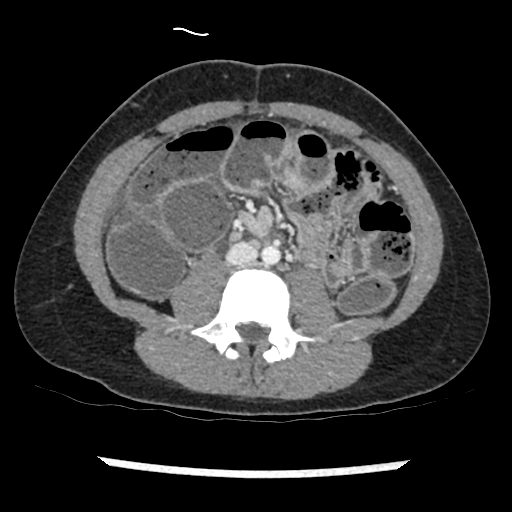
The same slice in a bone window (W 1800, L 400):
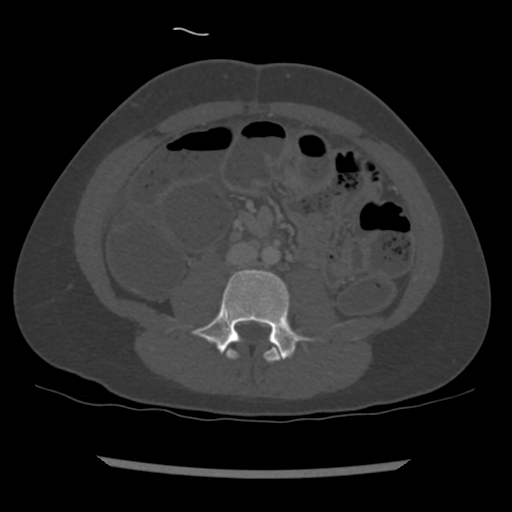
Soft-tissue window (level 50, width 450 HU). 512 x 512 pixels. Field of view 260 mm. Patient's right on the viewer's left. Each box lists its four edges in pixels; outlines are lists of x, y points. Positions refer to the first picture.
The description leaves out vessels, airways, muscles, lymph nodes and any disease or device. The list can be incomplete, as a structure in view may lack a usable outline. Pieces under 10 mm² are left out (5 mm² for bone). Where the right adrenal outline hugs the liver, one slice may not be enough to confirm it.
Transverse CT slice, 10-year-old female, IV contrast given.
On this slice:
Small intestine: outline (256, 118) (272, 120) (288, 128) (314, 129) (326, 138) (330, 147) (357, 149) (377, 164) (382, 174) (379, 199) (398, 202) (411, 222) (414, 258) (408, 271) (397, 277) (376, 272) (354, 273) (345, 276) (335, 289) (329, 289) (324, 283) (322, 268) (316, 263) (302, 263) (298, 257) (298, 227) (283, 210) (283, 203) (293, 195) (293, 191) (276, 178) (268, 182) (265, 196) (240, 190) (227, 192) (224, 204) (233, 216) (229, 230) (196, 252) (187, 250) (176, 240) (156, 210) (128, 198) (126, 183) (130, 175) (171, 138) (207, 126) with a hole (352, 213) (358, 215) (358, 241) (343, 240) (346, 256) (340, 260) (327, 250) (327, 242) (332, 233) (341, 228) (343, 216)
Large intestine: outline (132, 205) (156, 213) (184, 254) (183, 277) (174, 294) (166, 301) (151, 301) (132, 293) (112, 273) (106, 230) (121, 210); left=337, top=276, right=397, bottom=314
Bones: outline (244, 269) (265, 270) (285, 285) (289, 294) (289, 326) (296, 333) (313, 339) (298, 341) (290, 357) (267, 361) (263, 354) (273, 345) (268, 340) (271, 328) (253, 320) (239, 322) (234, 326) (241, 341) (231, 342) (227, 347) (238, 354) (235, 358) (227, 357) (224, 351) (220, 353) (214, 343) (192, 333) (207, 325) (217, 315) (228, 280) (234, 272)
Skin surface: outline (204, 60) (303, 64) (344, 76) (388, 106) (432, 156) (469, 216) (482, 251) (490, 295) (483, 339) (470, 361) (451, 380) (417, 397) (351, 411) (276, 416) (225, 415) (130, 401) (51, 364) (32, 348) (16, 316) (14, 281) (24, 242) (47, 195) (83, 144) (128, 97) (160, 74)